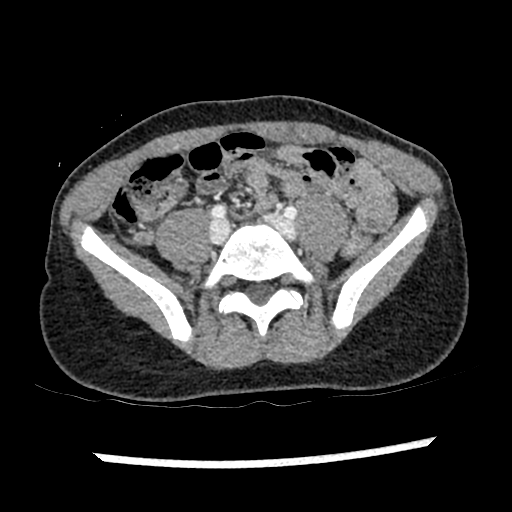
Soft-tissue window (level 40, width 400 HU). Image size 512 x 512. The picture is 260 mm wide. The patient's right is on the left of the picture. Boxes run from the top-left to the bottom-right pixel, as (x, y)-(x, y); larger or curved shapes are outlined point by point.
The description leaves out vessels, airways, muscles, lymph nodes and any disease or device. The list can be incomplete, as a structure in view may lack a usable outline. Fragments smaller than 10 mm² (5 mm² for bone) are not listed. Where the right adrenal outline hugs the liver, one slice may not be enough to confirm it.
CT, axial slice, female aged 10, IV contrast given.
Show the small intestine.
Outline (180, 175) (184, 178) (188, 185) (188, 191) (186, 195) (173, 209) (157, 217) (156, 216) (164, 188); outline (244, 130) (261, 134) (273, 148) (281, 144) (342, 145) (357, 157) (367, 159) (393, 188) (397, 203) (395, 221) (384, 232) (368, 231) (357, 223) (356, 210) (344, 204) (331, 190) (307, 192) (290, 199) (282, 191) (285, 181) (267, 173) (265, 180) (277, 199) (269, 211) (258, 213) (258, 191) (246, 182) (248, 170) (245, 167) (235, 169) (232, 181) (224, 188) (208, 194) (197, 193) (196, 182) (200, 175) (188, 165) (187, 152) (222, 134) with a hole (269, 157) (289, 163) (305, 163) (309, 172) (302, 175) (277, 168) (267, 161).
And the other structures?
Large intestine: outline (165, 150) (184, 151) (185, 163) (183, 168) (162, 188) (153, 220) (139, 222) (135, 226) (121, 222) (111, 209) (113, 196) (121, 182) (143, 158); (132, 230)-(154, 244); (342, 225)-(371, 258)
Bones: outline (87, 227) (91, 228) (118, 257) (139, 272) (154, 279) (175, 296) (191, 329) (187, 340) (184, 341) (173, 337) (163, 312) (148, 294) (115, 268) (83, 248) (81, 241) (84, 230); outline (257, 225) (265, 225) (276, 231) (311, 275) (311, 279) (309, 281) (299, 279) (289, 271) (260, 280) (245, 279) (225, 273) (212, 285) (206, 285) (230, 237) (244, 226); outline (282, 289) (288, 292) (297, 292) (301, 296) (303, 302) (298, 308) (285, 308) (277, 312) (269, 321) (263, 335) (259, 332) (255, 320) (249, 315) (234, 310) (224, 312) (219, 309) (219, 303) (221, 300) (227, 295) (231, 295) (236, 292) (244, 294) (253, 304) (260, 307) (265, 305) (276, 292); outline (417, 208) (420, 208) (423, 212) (426, 220) (425, 229) (398, 250) (378, 270) (361, 292) (356, 302) (351, 322) (346, 326) (338, 328) (332, 318) (343, 285) (350, 276) (376, 257) (395, 239)
Skin surface: outline (278, 95) (309, 98) (340, 108) (420, 146) (443, 166) (461, 219) (469, 277) (467, 316) (452, 351) (436, 368) (417, 379) (366, 391) (275, 391) (151, 403) (100, 393) (71, 379) (51, 357) (39, 319) (50, 217) (56, 195) (66, 178) (111, 139) (162, 110) (197, 101)